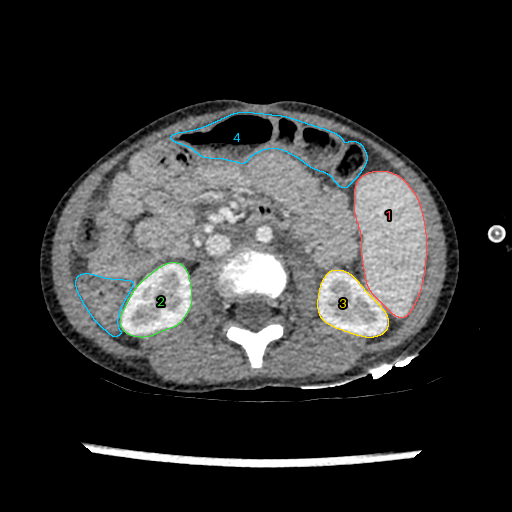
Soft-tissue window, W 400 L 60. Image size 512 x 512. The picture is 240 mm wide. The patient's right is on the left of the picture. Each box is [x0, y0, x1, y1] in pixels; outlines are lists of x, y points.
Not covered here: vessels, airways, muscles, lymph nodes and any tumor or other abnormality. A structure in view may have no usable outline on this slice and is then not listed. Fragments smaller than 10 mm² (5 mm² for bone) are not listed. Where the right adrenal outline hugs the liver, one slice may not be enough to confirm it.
Axial CT image, girl aged 6, with intravenous contrast.
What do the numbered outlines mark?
1: spleen
2: right kidney
3: left kidney
4: large intestine
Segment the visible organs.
[{"structure": "small intestine", "location": ["outline 166,137 201,158 242,165 267,150 280,150 291,155 325,183 348,194 359,235 356,263 349,268 320,269 284,229 266,222 249,223 248,212 255,193 240,186 210,189 201,196 193,229 191,259 164,260 136,279 91,272 88,260 78,256 71,246 80,210 91,200 108,197 113,175 119,170 130,169 129,159 135,152"]},
{"structure": "large intestine", "location": ["outline 83,273 94,274 105,278 130,280 133,282 119,311 117,319 118,327 121,331 119,335 112,336 103,329 93,319 83,304 75,286 76,277", "outline 237,112 281,115 324,128 345,142 360,143 367,155 366,163 347,187 341,187 328,174 281,149 263,149 246,162 239,163 203,157 170,138 172,134 200,128"]},
{"structure": "right kidney", "location": ["outline 169,262 180,263 189,275 191,304 187,313 177,325 150,336 140,337 126,333 120,325 120,315 133,290 154,270"]},
{"structure": "left kidney", "location": ["outline 331,270 343,270 351,274 385,311 388,326 382,334 373,337 356,335 336,328 320,317 317,308 319,288 323,278"]},
{"structure": "spleen", "location": ["outline 372,171 388,171 401,177 415,193 423,215 425,270 417,300 404,317 392,314 371,293 364,276 361,237 354,213 354,189 357,180"]},
{"structure": "bones", "location": ["[222, 251, 285, 297]", "outline 272,324 279,325 283,331 282,334 278,338 272,340 267,344 262,355 261,364 258,367 254,367 251,364 244,348 239,343 232,340 227,333 229,329 232,327 237,327 256,333"]},
{"structure": "skin surface", "location": ["outline 218,100 249,106 299,102 335,112 396,148 432,182 453,222 458,270 445,315 415,357 408,356 394,365 384,365 348,382 307,384 297,389 189,393 145,385 115,374 83,355 60,332 44,299 40,256 46,227 63,195 91,165 139,129 176,110"]}]